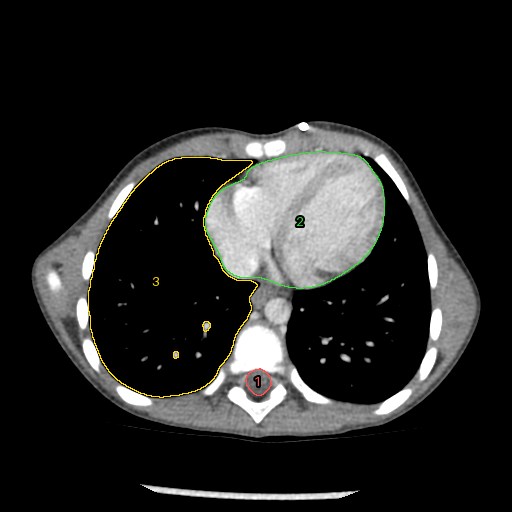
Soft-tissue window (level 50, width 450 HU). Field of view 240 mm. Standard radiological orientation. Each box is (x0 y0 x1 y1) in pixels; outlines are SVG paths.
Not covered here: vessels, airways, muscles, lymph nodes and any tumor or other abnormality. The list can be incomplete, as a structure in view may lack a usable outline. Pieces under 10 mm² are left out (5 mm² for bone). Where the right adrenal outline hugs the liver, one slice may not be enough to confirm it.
Axial CT image, 7-year-old girl, IV and oral contrast given.
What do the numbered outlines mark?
1: vertebral canal
2: heart
3: right lung
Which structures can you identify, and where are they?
Vertebral canal: (245 368 271 395)
Right lung: outline M181 157L252 161L212 196L205 210L203 225L222 269L237 280H251L257 286L249 297L251 310L247 319L235 335L231 351L214 378L195 391L159 397L140 393L121 383L102 362L90 329L88 290L100 243L123 203L156 167Z
Left lung: outline M372 164L390 178L415 220L427 261L430 313L425 350L411 378L381 401L359 403L329 397L309 386L290 358L286 333L295 292L320 288L337 280L362 263L374 248L384 225L386 198L382 181Z
Heart: outline M316 151L360 156L379 179L383 189L384 215L372 248L341 275L312 287H288L260 277H239L227 271L205 228L206 212L214 196L243 179L256 164Z
Esophagus: (252 289 269 305)
Bone: (48 272 60 289); (76 298 87 328); (82 252 93 279); (83 339 99 370); outline M129 184L133 185L128 194L115 213L111 217H109L108 214L114 200L118 194Z; (116 386 151 405); (205 371 224 394); outline M278 384H280L286 392L283 398L258 422H256L247 411L232 401L228 396L232 388L239 387L244 391L246 397L250 401L255 403L264 402L269 399L271 392Z; (230 325 282 372); (246 140 285 156); outline M293 369H295L298 376L305 385L328 401L326 403H318L308 400L291 380V372Z; outline M380 154H383L385 156L401 178L408 194L407 199L402 194L392 178L375 159Z; (375 389 411 414); (419 348 436 379); (428 254 437 287); (430 308 442 340)
Body surface (skin): outline M310 121L352 126L387 144L407 167L431 213L463 260L477 289L479 314L473 333L454 366L428 395L398 417L377 426L325 439H239L157 423L115 404L76 367L44 318L32 283V271L39 255L98 198L134 157L161 140L204 127L265 133Z